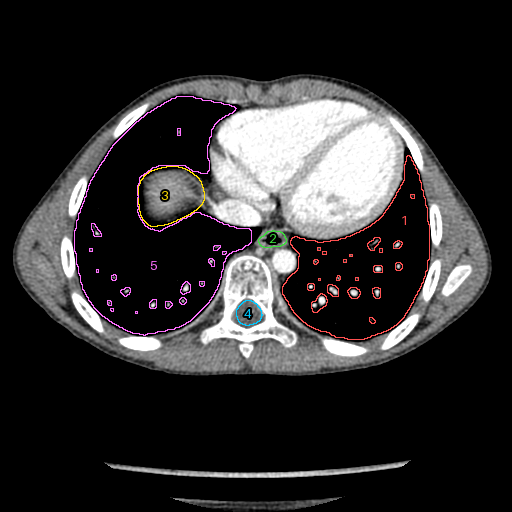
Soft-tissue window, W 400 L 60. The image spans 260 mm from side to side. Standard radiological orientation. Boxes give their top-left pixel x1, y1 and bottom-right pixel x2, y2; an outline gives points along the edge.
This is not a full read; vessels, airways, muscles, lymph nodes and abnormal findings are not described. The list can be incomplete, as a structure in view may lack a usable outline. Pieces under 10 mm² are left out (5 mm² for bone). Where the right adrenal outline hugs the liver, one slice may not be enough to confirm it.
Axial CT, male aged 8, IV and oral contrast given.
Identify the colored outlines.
1: left lung
2: esophagus
3: liver
4: spinal canal
5: right lung
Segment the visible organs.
| Label | Position |
|---|---|
| Spinal canal | x1=236 y1=300 x2=262 y2=325 |
| Right lung | outline [176, 96, 193, 96, 236, 108, 211, 130, 207, 146, 207, 173, 192, 171, 184, 165, 159, 165, 139, 178, 137, 211, 140, 218, 146, 226, 159, 231, 194, 212, 200, 212, 230, 226, 249, 228, 251, 242, 226, 257, 217, 289, 190, 321, 174, 329, 143, 335, 112, 323, 88, 300, 76, 264, 74, 230, 90, 180, 112, 145, 147, 112] |
| Left lung | outline [407, 155, 419, 174, 429, 224, 427, 270, 409, 309, 393, 327, 364, 339, 335, 337, 307, 325, 293, 312, 282, 294, 283, 284, 298, 267, 299, 254, 290, 244, 291, 238, 297, 236, 318, 242, 337, 240, 369, 226, 383, 214, 400, 187] with a hole [329, 284, 338, 289, 337, 296, 327, 291] with a hole [351, 287, 360, 292, 356, 298, 347, 291] with a hole [321, 293, 326, 297, 326, 304, 314, 312, 311, 303] |
| Heart | outline [336, 100, 356, 104, 374, 114, 391, 129, 398, 143, 395, 186, 372, 219, 346, 231, 312, 234, 240, 199, 223, 186, 208, 150, 224, 121, 253, 108] |
| Esophagus | x1=258 y1=230 x2=286 y2=247 |
| Liver | outline [166, 166, 182, 167, 196, 175, 203, 187, 204, 200, 196, 210, 176, 221, 150, 226, 140, 215, 138, 185, 146, 173] |
| Bones | x1=61 y1=238 x2=74 y2=276; outline [81, 179, 85, 180, 85, 191, 76, 212, 74, 214, 71, 214, 68, 210, 69, 200, 74, 187]; outline [74, 294, 76, 294, 85, 303, 89, 305, 97, 314, 102, 327, 101, 331, 98, 331, 91, 326, 77, 310, 72, 299, 72, 296]; outline [143, 105, 146, 105, 146, 107, 141, 115, 117, 136, 114, 133, 114, 131, 119, 123, 129, 113]; x1=120 y1=337 x2=158 y2=350; outline [241, 256, 253, 256, 267, 266, 273, 293, 271, 311, 275, 320, 295, 335, 295, 342, 292, 345, 287, 347, 273, 337, 261, 337, 247, 342, 253, 348, 246, 357, 240, 349, 240, 345, 245, 342, 234, 337, 215, 337, 206, 343, 202, 341, 203, 332, 218, 324, 224, 317, 223, 292, 226, 272, 230, 263] with a hole [246, 296, 256, 302, 266, 315, 262, 323, 247, 329, 235, 324, 229, 318, 236, 305]; x1=325 y1=339 x2=365 y2=356; outline [413, 315, 417, 316, 417, 321, 412, 329, 397, 343, 384, 349, 382, 346, 389, 334, 410, 316]; outline [390, 118, 395, 119, 408, 132, 417, 144, 422, 156, 421, 168, 415, 162, 404, 138, 389, 123]; x1=423 y1=261 x2=440 y2=300; x1=430 y1=205 x2=442 y2=244; outline [462, 265, 468, 265, 470, 267, 470, 272, 451, 293, 445, 295, 442, 292, 442, 289, 446, 284, 449, 275, 457, 266] |
| Skin surface | outline [297, 74, 346, 80, 370, 90, 392, 105, 420, 134, 471, 208, 487, 242, 491, 269, 481, 295, 453, 323, 412, 351, 361, 369, 316, 375, 180, 375, 141, 367, 104, 353, 58, 324, 29, 296, 13, 264, 18, 232, 65, 166, 113, 116, 149, 90, 181, 78, 229, 75, 267, 80] |